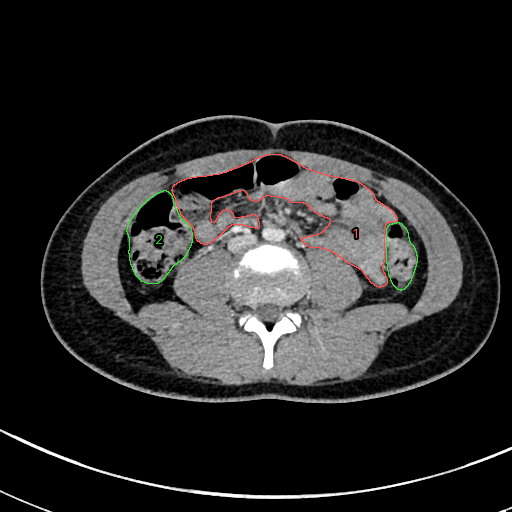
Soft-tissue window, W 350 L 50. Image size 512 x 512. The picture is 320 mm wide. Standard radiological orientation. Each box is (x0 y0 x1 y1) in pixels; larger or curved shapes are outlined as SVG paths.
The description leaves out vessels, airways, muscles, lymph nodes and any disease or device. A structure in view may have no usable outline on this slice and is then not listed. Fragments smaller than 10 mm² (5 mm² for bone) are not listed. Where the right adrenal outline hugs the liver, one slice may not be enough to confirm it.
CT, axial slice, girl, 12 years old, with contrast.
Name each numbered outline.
1: small intestine
2: large intestine
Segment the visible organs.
| Organ or tissue | Where |
|---|---|
| Large intestine | outline M163 190L172 195L180 217L191 228L192 242L186 255L161 281L146 283L135 275L130 264L126 229L135 211L148 198Z; (386 222 417 290) |
| Small intestine | outline M266 154H281L316 172L355 180L394 212L397 220L388 222L384 228L382 268L387 278L385 285H374L360 269L333 252L307 246L300 238L321 232L330 220L305 203L291 202L283 197L267 195L254 201L243 190L219 197L211 203L212 222L222 210L228 209L235 217L255 214L259 226L232 224L210 243L196 240L193 228L180 214L172 186L186 178L225 172Z |
| Skeleton | (240 245 297 273); outline M289 313L297 314L300 317V323L299 325L295 326L294 331L283 333L275 341L272 350L273 365L270 368H265L263 366L264 347L260 337L254 331L246 330L244 328L246 323L244 322L240 324V319L247 317L245 319L247 321L251 317H254L263 324L268 332H270L276 323L283 317H287Z |
| Outer skin contour | outline M223 114L272 122L329 120L347 124L392 144L443 184L477 220L497 261L500 285L497 316L480 349L451 373L427 384L391 395L342 403L283 399L202 402L161 397L113 381L77 359L52 331L42 304L41 267L54 228L78 196L129 152L170 128Z |